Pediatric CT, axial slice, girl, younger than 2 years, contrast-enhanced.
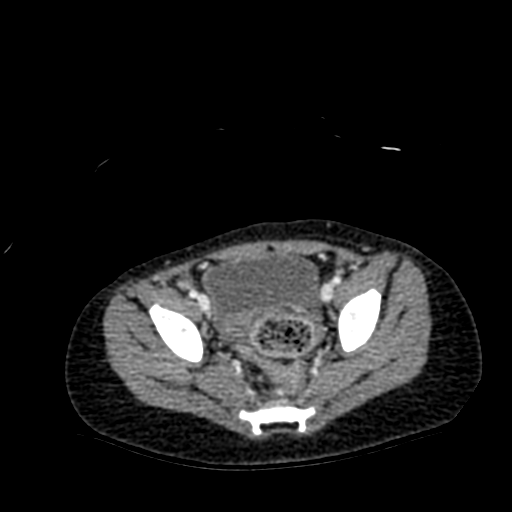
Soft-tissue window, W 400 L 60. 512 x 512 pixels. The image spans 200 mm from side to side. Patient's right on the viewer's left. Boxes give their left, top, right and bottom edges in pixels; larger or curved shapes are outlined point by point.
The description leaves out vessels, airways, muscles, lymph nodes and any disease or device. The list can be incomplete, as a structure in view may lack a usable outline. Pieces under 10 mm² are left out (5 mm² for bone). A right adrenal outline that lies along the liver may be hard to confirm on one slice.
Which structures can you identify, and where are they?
[{"structure": "bladder", "location": ["outline (268, 253) (300, 256) (310, 262) (316, 272) (313, 298) (307, 304) (275, 307) (245, 319) (225, 319) (206, 291) (204, 274) (228, 261)"]},
{"structure": "large bowel", "location": ["outline (277, 311) (316, 315) (321, 319) (323, 331) (318, 343) (302, 354) (290, 357) (266, 355) (266, 358) (283, 368) (276, 379) (269, 381) (266, 373) (258, 365) (220, 338) (213, 320) (217, 318) (223, 323) (237, 323) (255, 320)"]},
{"structure": "rectum", "location": ["outline (291, 362) (300, 363) (303, 365) (305, 369) (305, 377) (300, 387) (297, 390) (280, 397) (266, 395) (265, 391) (281, 378) (286, 366)"]},
{"structure": "bone", "location": ["outline (155, 304) (181, 314) (195, 326) (202, 343) (202, 355) (197, 362) (189, 361) (180, 357) (163, 340) (149, 312) (151, 307)", "outline (276, 406) (289, 406) (298, 409) (307, 409) (312, 407) (314, 409) (314, 413) (305, 419) (305, 429) (303, 431) (299, 430) (299, 423) (296, 420) (283, 420) (270, 421) (266, 423) (261, 422) (259, 424) (260, 433) (258, 434) (255, 434) (253, 432) (252, 425) (248, 420) (242, 419) (239, 416) (242, 410) (246, 412) (255, 412) (260, 409)", "left=338, top=289, right=380, bottom=352"]},
{"structure": "body surface (skin)", "location": ["outline (298, 218) (338, 220) (396, 238) (432, 258) (454, 279) (477, 325) (483, 367) (473, 391) (449, 422) (379, 451) (350, 459) (275, 470) (220, 471) (162, 461) (113, 445) (82, 421) (66, 392) (64, 358) (74, 322) (95, 293) (128, 268) (213, 234) (261, 220)"]}]